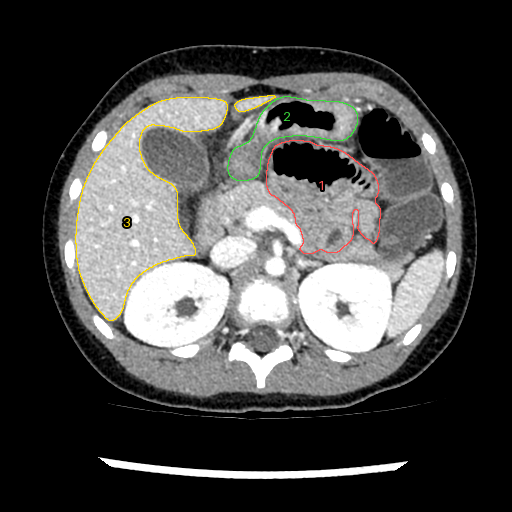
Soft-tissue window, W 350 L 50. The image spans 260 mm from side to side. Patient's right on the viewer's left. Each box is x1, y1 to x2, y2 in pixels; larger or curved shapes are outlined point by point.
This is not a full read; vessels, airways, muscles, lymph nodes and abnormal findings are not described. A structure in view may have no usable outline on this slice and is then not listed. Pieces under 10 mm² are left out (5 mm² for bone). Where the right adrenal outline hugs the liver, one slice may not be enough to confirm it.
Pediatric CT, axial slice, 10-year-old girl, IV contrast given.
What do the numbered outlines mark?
1: small intestine
2: stomach
3: liver
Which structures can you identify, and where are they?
[{"structure": "liver", "location": ["outline [176, 97, 216, 98, 227, 104, 222, 123, 213, 129, 182, 131, 152, 124, 142, 131, 139, 139, 139, 150, 147, 168, 171, 183, 177, 191, 178, 222, 193, 243, 195, 254, 163, 261, 140, 274, 127, 291, 120, 314, 108, 320, 93, 303, 78, 270, 75, 234, 82, 188, 102, 150, 127, 121, 158, 101]", "outline [267, 95, 274, 95, 275, 97, 261, 105, 245, 111, 238, 111, 234, 106, 234, 104, 241, 99]"]},
{"structure": "right kidney", "location": ["outline [175, 261, 200, 264, 224, 276, 229, 283, 228, 300, 218, 323, 204, 336, 184, 345, 157, 346, 129, 332, 124, 323, 124, 311, 130, 290, 144, 274]"]},
{"structure": "gallbladder", "location": ["outline [150, 127, 163, 127, 185, 134, 203, 149, 207, 158, 207, 177, 202, 185, 198, 187, 182, 185, 162, 177, 149, 167, 142, 153, 141, 141, 143, 134]"]},
{"structure": "large intestine", "location": ["x1=180 y1=212 x2=190 y2=230", "outline [375, 105, 390, 110, 411, 130, 425, 154, 433, 192, 443, 207, 442, 224, 425, 234, 420, 252, 407, 263, 392, 263, 385, 267, 381, 264, 380, 246, 389, 202, 382, 193, 375, 168, 361, 155, 356, 142, 360, 116]"]},
{"structure": "duodenum", "location": ["outline [214, 189, 217, 189, 219, 192, 215, 207, 217, 217, 224, 230, 224, 234, 211, 245, 205, 255, 202, 255, 199, 253, 195, 245, 195, 238, 198, 230, 198, 225, 196, 221, 197, 210, 203, 196]"]},
{"structure": "pancreas", "location": ["outline [252, 180, 261, 182, 264, 185, 267, 194, 283, 205, 291, 213, 293, 219, 290, 221, 279, 214, 270, 205, 261, 203, 249, 209, 244, 215, 243, 222, 245, 232, 241, 235, 232, 235, 222, 223, 218, 214, 217, 204, 219, 198, 224, 192, 234, 186]", "outline [359, 239, 367, 241, 373, 247, 378, 255, 376, 259, 370, 261, 350, 259, 330, 262, 315, 257, 313, 255, 317, 252, 322, 252, 326, 254, 337, 254, 353, 241]", "x1=385 y1=266 x2=402 y2=282"]},
{"structure": "stomach", "location": ["outline [283, 96, 346, 103, 357, 113, 355, 129, 343, 140, 305, 135, 276, 138, 263, 148, 256, 177, 248, 180, 232, 178, 227, 170, 232, 150, 250, 139, 262, 111, 272, 101]"]},
{"structure": "spinal canal", "location": ["outline [262, 325, 267, 325, 271, 327, 277, 334, 277, 340, 274, 346, 267, 351, 261, 351, 256, 349, 252, 341, 252, 330]"]},
{"structure": "small intestine", "location": ["outline [289, 140, 337, 148, 374, 174, 379, 190, 375, 202, 380, 208, 379, 232, 374, 243, 358, 230, 358, 211, 355, 209, 352, 213, 352, 238, 339, 251, 320, 249, 303, 253, 299, 249, 303, 239, 294, 214, 271, 195, 266, 186, 267, 163, 272, 149]"]},
{"structure": "left adrenal gland", "location": ["x1=295 y1=253 x2=323 y2=269"]},
{"structure": "left kidney", "location": ["outline [346, 262, 377, 268, 390, 281, 391, 307, 387, 325, 376, 346, 365, 352, 344, 351, 325, 343, 308, 327, 299, 306, 299, 287, 307, 276, 324, 266]"]},
{"structure": "spleen", "location": ["outline [435, 249, 439, 249, 443, 255, 443, 269, 431, 299, 419, 317, 409, 327, 395, 335, 389, 336, 387, 334, 388, 327, 399, 284, 416, 261]"]},
{"structure": "bones", "location": ["x1=64 y1=241 x2=74 y2=266", "x1=70 y1=180 x2=81 y2=198", "x1=92 y1=132 x2=106 y2=150", "x1=94 y1=317 x2=112 y2=337", "x1=173 y1=344 x2=198 y2=357", "outline [236, 343, 242, 344, 251, 352, 261, 358, 281, 346, 289, 347, 291, 350, 291, 356, 288, 359, 276, 364, 266, 376, 264, 384, 260, 387, 257, 384, 255, 374, 248, 364, 244, 361, 230, 358, 230, 351]", "outline [255, 282, 271, 284, 283, 292, 287, 307, 287, 314, 285, 317, 272, 321, 266, 319, 252, 319, 241, 313, 239, 310, 241, 296, 243, 292]", "x1=327 y1=350 x2=349 y2=361", "x1=403 y1=325 x2=420 y2=344", "x1=422 y1=134 x2=435 y2=152", "x1=442 y1=183 x2=453 y2=201", "x1=446 y1=253 x2=455 y2=275"]},
{"structure": "skin surface", "location": ["outline [205, 44, 315, 46, 367, 56, 398, 73, 453, 140, 469, 174, 475, 203, 477, 246, 473, 283, 455, 335, 442, 353, 411, 381, 340, 409, 213, 413, 166, 407, 138, 399, 100, 375, 75, 344, 54, 302, 43, 256, 44, 205, 56, 164, 77, 129, 124, 73, 161, 52]"]}]